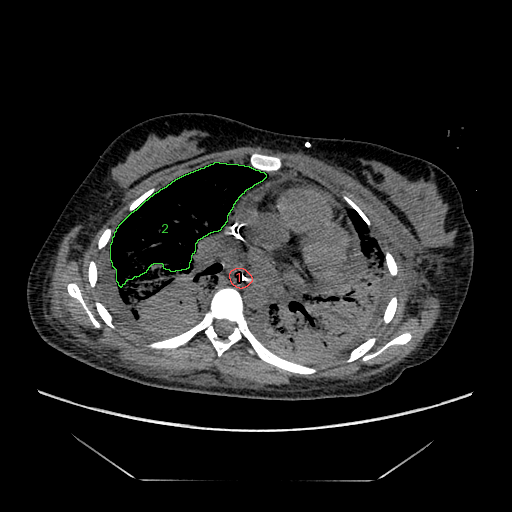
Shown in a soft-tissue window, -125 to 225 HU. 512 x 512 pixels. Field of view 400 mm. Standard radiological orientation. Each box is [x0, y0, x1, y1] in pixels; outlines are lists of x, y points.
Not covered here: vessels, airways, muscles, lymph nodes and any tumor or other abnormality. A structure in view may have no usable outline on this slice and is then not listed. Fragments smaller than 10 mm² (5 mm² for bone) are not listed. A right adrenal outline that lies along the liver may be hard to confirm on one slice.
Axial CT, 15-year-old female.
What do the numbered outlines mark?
1: esophagus
2: right lung
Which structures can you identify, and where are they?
Vertebral canal: outline 223,318 228,319 234,325 233,331 227,336 218,335 214,327 216,320. Right lung at outline 214,162 249,166 264,172 266,177 238,198 220,230 197,241 188,268 170,271 161,263 154,263 146,272 128,279 120,287 110,260 110,244 118,225 175,179. Left lung at outline 349,209 354,210 361,217 377,239 383,253 383,259 381,262 373,256 365,255 360,249 357,237 346,215. The heart is at outline 285,185 302,185 318,190 346,224 351,237 351,260 346,273 334,283 318,287 283,285 257,273 228,251 226,232 241,210 257,197. The esophagus is at outline 235,268 243,268 251,275 252,281 247,286 239,288 231,283 229,273 231,270. The right breast is at outline 182,113 211,114 246,125 253,133 253,140 246,146 217,149 167,165 134,183 118,199 99,197 92,185 92,172 107,148 124,132 142,122. Left breast: outline 346,142 380,146 428,162 441,170 459,194 471,231 470,252 454,260 432,254 372,190 342,166 338,151. Bone: outline 70,284 75,284 78,287 83,301 82,303 77,298 70,295 68,292 68,286; outline 92,262 95,265 97,273 97,277 93,285 90,283 88,278 88,271 90,264; [88, 313, 98, 326]; outline 97,304 102,305 107,311 111,317 111,325 107,324 101,317 97,309; [98, 230, 109, 247]; outline 150,190 150,194 136,207 132,209 130,207 138,198; outline 227,288 238,293 241,299 241,313 248,330 268,351 279,358 310,368 313,371 311,373 297,373 263,360 243,334 221,354 218,354 204,329 197,331 187,341 176,347 155,347 153,345 178,336 199,324 211,311 211,303 214,296 219,291 with a hole 214,317 226,318 238,324 238,327 229,337 229,342 222,343 214,339 215,333 210,325; outline 254,155 276,158 279,161 279,166 276,169 261,169 256,167 252,163 252,157; outline 348,200 353,202 359,208 368,220 368,222 365,221 363,217 348,202; outline 370,339 373,340 373,344 366,352 366,354 369,356 374,355 368,359 365,359 363,356 360,356 351,361 350,357 352,352; outline 394,298 396,300 395,312 392,318 389,321 386,321 384,319 386,308 390,301; [386, 254, 397, 274]; outline 406,333 410,336 408,341 401,344 395,343 387,346 387,344 392,340. Body surface (skin): outline 180,113 222,116 280,134 368,142 420,158 441,169 454,183 463,203 473,238 473,264 467,292 455,322 437,352 369,395 281,401 190,393 143,385 86,365 46,342 30,316 28,278 62,211 103,152 122,133 146,120.